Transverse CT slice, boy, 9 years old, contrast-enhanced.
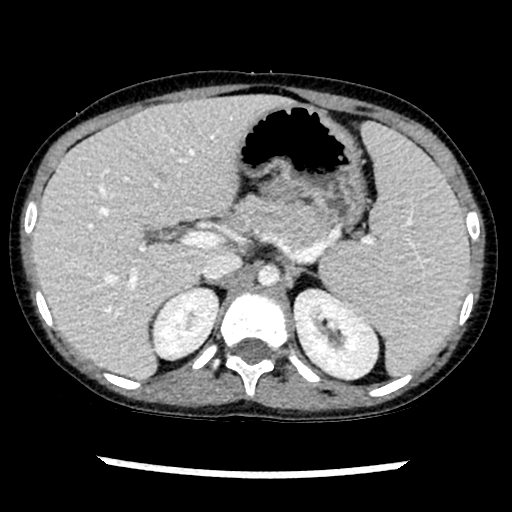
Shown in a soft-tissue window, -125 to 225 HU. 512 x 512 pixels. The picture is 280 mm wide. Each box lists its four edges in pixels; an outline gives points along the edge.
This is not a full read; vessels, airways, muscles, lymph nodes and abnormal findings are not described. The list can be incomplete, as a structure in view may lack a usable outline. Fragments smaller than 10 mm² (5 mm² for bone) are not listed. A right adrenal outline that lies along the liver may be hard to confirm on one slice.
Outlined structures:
Liver: outline (238, 95) (272, 95) (295, 101) (261, 111) (243, 129) (234, 155) (237, 186) (228, 208) (212, 215) (180, 220) (166, 227) (143, 226) (140, 229) (143, 240) (148, 243) (220, 248) (204, 262) (199, 280) (167, 298) (151, 317) (147, 333) (157, 361) (154, 371) (147, 377) (134, 378) (96, 365) (79, 353) (60, 331) (36, 270) (33, 251) (36, 222) (52, 175) (71, 148) (137, 112) (173, 102). Gallbladder at left=142, top=228, right=169, bottom=242. The right kidney is at outline (196, 287) (208, 288) (217, 296) (219, 306) (213, 326) (194, 351) (177, 360) (164, 359) (156, 353) (152, 339) (156, 316) (174, 296). The pancreas is at outline (249, 195) (256, 195) (267, 202) (283, 206) (311, 204) (331, 228) (311, 248) (298, 251) (275, 235) (258, 229) (235, 226) (229, 221) (228, 216) (238, 203). Spinal canal: left=235, top=338, right=270, bottom=365. Stomach at outline (290, 103) (304, 103) (323, 109) (351, 134) (359, 146) (360, 170) (366, 181) (367, 193) (363, 213) (353, 225) (345, 226) (322, 216) (307, 190) (285, 177) (278, 164) (258, 177) (251, 177) (236, 163) (242, 136) (249, 125) (265, 112). Small intestine at left=257, top=176, right=306, bottom=205. The left kidney is at outline (308, 288) (327, 292) (356, 313) (374, 331) (378, 341) (378, 355) (368, 373) (357, 379) (343, 380) (326, 373) (308, 357) (294, 320) (294, 300). Spleen at outline (366, 121) (378, 122) (398, 132) (435, 161) (457, 196) (469, 239) (469, 278) (455, 324) (440, 348) (425, 363) (402, 376) (392, 376) (387, 371) (382, 334) (330, 291) (318, 273) (322, 254) (334, 242) (353, 239) (369, 243) (375, 239) (368, 217) (378, 188) (374, 160) (360, 131) (361, 124). The bones are at left=24, top=203, right=36, bottom=232; left=36, top=292, right=52, bottom=325; left=104, top=374, right=139, bottom=389; left=193, top=346, right=215, bottom=368; outline (245, 294) (264, 297) (279, 307) (283, 315) (286, 333) (285, 340) (281, 344) (275, 347) (255, 336) (244, 337) (230, 345) (226, 342) (221, 329) (224, 317) (232, 303); outline (230, 356) (237, 356) (248, 365) (254, 365) (263, 360) (268, 360) (272, 363) (273, 368) (259, 375) (255, 383) (254, 391) (250, 395) (246, 391) (242, 376) (236, 370) (226, 365) (228, 358); left=290, top=356, right=318, bottom=382; outline (407, 375) (410, 376) (409, 380) (404, 385) (392, 392) (381, 396) (372, 395) (370, 393) (372, 390) (380, 388); left=459, top=294, right=472, bottom=323; left=466, top=212, right=479, bottom=239. Skin surface: outline (202, 70) (305, 74) (383, 90) (429, 115) (461, 151) (485, 193) (495, 223) (495, 291) (487, 321) (477, 341) (463, 360) (427, 393) (390, 413) (344, 421) (292, 423) (245, 417) (188, 419) (152, 415) (128, 409) (94, 394) (61, 368) (37, 340) (16, 297) (9, 255) (12, 205) (31, 158) (58, 127) (103, 96) (146, 80).